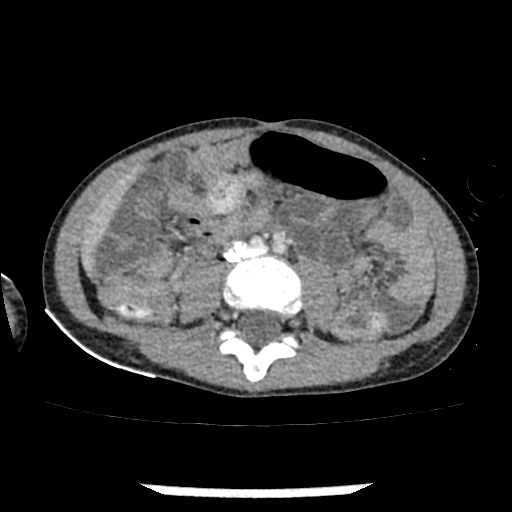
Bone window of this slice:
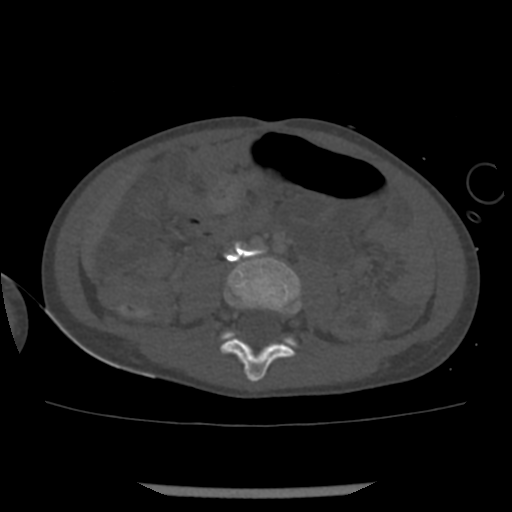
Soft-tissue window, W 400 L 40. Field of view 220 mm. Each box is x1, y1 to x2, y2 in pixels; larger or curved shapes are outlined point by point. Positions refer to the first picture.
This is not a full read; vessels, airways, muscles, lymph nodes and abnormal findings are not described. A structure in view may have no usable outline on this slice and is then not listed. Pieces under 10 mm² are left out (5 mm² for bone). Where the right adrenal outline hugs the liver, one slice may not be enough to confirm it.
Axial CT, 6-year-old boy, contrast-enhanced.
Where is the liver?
Outline [142, 163, 144, 163, 143, 166, 115, 205, 95, 242, 91, 256, 90, 268, 87, 271, 81, 258, 81, 241, 86, 223, 91, 213, 102, 198, 119, 180].
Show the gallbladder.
At x1=137 y1=192 x2=160 y2=216.
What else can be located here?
- Small bowel: outline [250, 133, 245, 144, 247, 164, 234, 165, 210, 179, 205, 190, 203, 211, 170, 212, 163, 219, 161, 225, 171, 248, 169, 255, 111, 275, 97, 279, 92, 277, 95, 246, 119, 203, 147, 165, 176, 148, 193, 151] with a hole [146, 190, 155, 192, 161, 201, 161, 211, 152, 218, 140, 216, 135, 210, 137, 194]; outline [391, 183, 404, 190, 420, 213, 427, 228, 434, 265, 433, 285, 419, 315, 412, 325, 396, 334, 388, 332, 386, 313, 379, 308, 371, 309, 360, 327, 350, 327, 340, 310, 337, 276, 321, 263, 300, 257, 276, 222, 277, 209, 284, 201, 305, 194, 360, 207, 361, 222, 367, 226, 378, 215]
- Large bowel: outline [156, 261, 171, 263, 169, 287, 173, 308, 167, 321, 147, 323, 124, 319, 101, 303, 96, 289, 100, 280]; outline [270, 129, 299, 134, 377, 165, 386, 175, 388, 187, 375, 216, 365, 224, 363, 208, 358, 204, 284, 187, 273, 202, 271, 220, 261, 230, 223, 237, 189, 235, 182, 224, 183, 216, 204, 213, 206, 194, 213, 179, 229, 170, 247, 167, 248, 142, 260, 132]; outline [372, 310, 381, 311, 386, 318, 385, 327, 379, 336, 373, 339, 352, 341, 340, 339, 334, 335, 332, 330, 332, 323, 334, 315, 337, 312, 341, 315, 344, 323, 350, 329, 359, 330, 365, 325, 368, 315]
- Bone: outline [227, 331, 233, 332, 235, 338, 247, 344, 255, 355, 257, 355, 269, 344, 282, 343, 284, 338, 291, 337, 296, 343, 296, 346, 290, 347, 295, 354, 290, 357, 276, 358, 267, 367, 265, 374, 260, 379, 251, 381, 247, 378, 244, 372, 244, 365, 238, 357, 233, 353, 222, 353, 220, 350, 220, 346, 225, 341, 221, 338, 221, 335]; outline [256, 257, 272, 257, 283, 262, 295, 273, 299, 279, 300, 293, 284, 307, 290, 308, 298, 300, 301, 305, 297, 311, 290, 313, 260, 306, 241, 307, 231, 305, 227, 301, 224, 292, 228, 292, 234, 301, 239, 299, 227, 284, 228, 275, 239, 262, 246, 262]
- Body surface (skin): x1=1 y1=292 x2=18 y2=308; outline [215, 118, 248, 118, 268, 123, 310, 120, 340, 126, 406, 164, 447, 201, 473, 244, 479, 284, 467, 330, 457, 346, 438, 365, 410, 379, 355, 391, 237, 397, 160, 379, 144, 369, 109, 361, 67, 331, 44, 306, 42, 262, 46, 240, 54, 219, 72, 191, 97, 166, 121, 150, 171, 128]